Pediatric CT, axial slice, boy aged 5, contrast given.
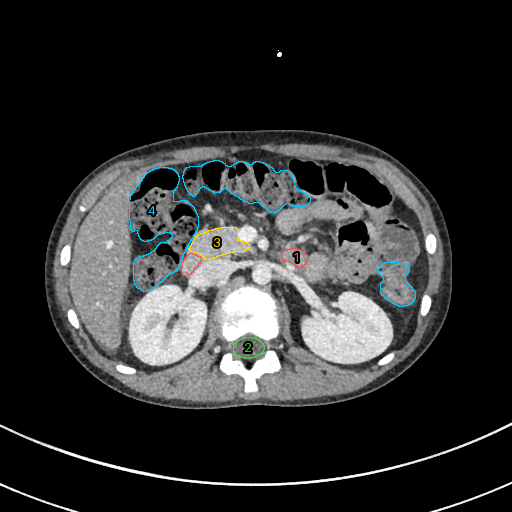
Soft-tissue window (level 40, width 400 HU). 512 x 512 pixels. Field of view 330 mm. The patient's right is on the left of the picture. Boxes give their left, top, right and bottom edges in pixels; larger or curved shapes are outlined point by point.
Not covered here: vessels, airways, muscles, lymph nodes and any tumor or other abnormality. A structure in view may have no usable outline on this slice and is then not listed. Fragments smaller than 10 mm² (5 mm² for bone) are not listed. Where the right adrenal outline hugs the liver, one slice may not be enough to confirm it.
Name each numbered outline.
1: duodenum
2: spinal canal
3: pancreas
4: large intestine
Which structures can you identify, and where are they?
| Organ or tissue | Where |
|---|---|
| Liver | outline (142, 172) (127, 197) (130, 262) (120, 302) (120, 341) (114, 349) (107, 349) (90, 332) (72, 298) (72, 255) (80, 227) (93, 208) (122, 182) |
| Large intestine | outline (158, 167) (172, 168) (178, 173) (179, 181) (173, 200) (187, 200) (194, 207) (198, 227) (183, 254) (179, 268) (151, 289) (143, 291) (134, 284) (134, 260) (149, 253) (172, 235) (165, 232) (151, 240) (141, 240) (137, 231) (130, 229) (129, 199) (144, 175); outline (213, 160) (222, 161) (228, 166) (238, 161) (249, 164) (259, 161) (269, 165) (276, 172) (287, 170) (293, 178) (295, 187) (306, 193) (310, 201) (302, 207) (286, 203) (279, 210) (270, 212) (258, 202) (248, 203) (226, 188) (220, 192) (213, 192) (203, 186) (194, 196) (190, 195) (182, 178) (184, 169); left=378, top=262, right=415, bottom=306 |
| Right kidney | outline (165, 284) (175, 285) (186, 296) (203, 301) (206, 306) (206, 319) (201, 336) (190, 352) (172, 363) (152, 365) (142, 361) (132, 350) (129, 322) (137, 303) (147, 293) |
| Duodenum | left=181, top=253, right=201, bottom=275; left=280, top=248, right=307, bottom=267 |
| Pancreas | left=188, top=227, right=249, bottom=259 |
| Spinal canal | left=233, top=337, right=264, bottom=358 |
| Small intestine | outline (292, 157) (318, 163) (339, 161) (356, 164) (382, 181) (393, 193) (393, 213) (412, 228) (417, 238) (419, 253) (414, 264) (382, 261) (376, 272) (361, 283) (329, 277) (320, 282) (308, 280) (302, 271) (310, 255) (315, 251) (329, 257) (334, 254) (337, 222) (314, 217) (299, 231) (289, 235) (277, 228) (275, 218) (280, 211) (303, 208) (316, 201) (298, 187) (287, 166) |
| Left kidney | outline (346, 291) (357, 292) (374, 302) (386, 315) (393, 331) (391, 341) (382, 352) (359, 363) (335, 362) (319, 356) (306, 345) (301, 333) (301, 319) (304, 316) (324, 318) (334, 324) (336, 316) (343, 312) (338, 306) (339, 296) |
| Skeleton | left=60, top=246, right=69, bottom=264; left=68, top=310, right=78, bottom=327; left=116, top=365, right=135, bottom=373; outline (269, 350) (275, 353) (280, 367) (277, 371) (271, 373) (266, 372) (257, 377) (255, 379) (255, 383) (257, 386) (257, 389) (255, 391) (246, 392) (244, 390) (245, 380) (242, 376) (239, 374) (227, 374) (220, 368) (222, 358) (224, 355) (229, 353) (231, 354) (233, 361) (238, 360) (245, 369) (250, 370) (254, 364) (258, 360) (263, 358) (266, 352); left=222, top=288, right=278, bottom=340; left=379, top=354, right=393, bottom=364; left=421, top=295, right=430, bottom=315; left=426, top=234, right=435, bottom=253 |
| Outer skin contour | outline (222, 130) (308, 130) (358, 140) (389, 154) (432, 195) (443, 215) (451, 249) (449, 305) (433, 340) (397, 377) (364, 395) (321, 405) (185, 409) (148, 403) (116, 391) (95, 377) (68, 349) (50, 315) (44, 268) (50, 234) (71, 193) (93, 170) (118, 154) (169, 138) |